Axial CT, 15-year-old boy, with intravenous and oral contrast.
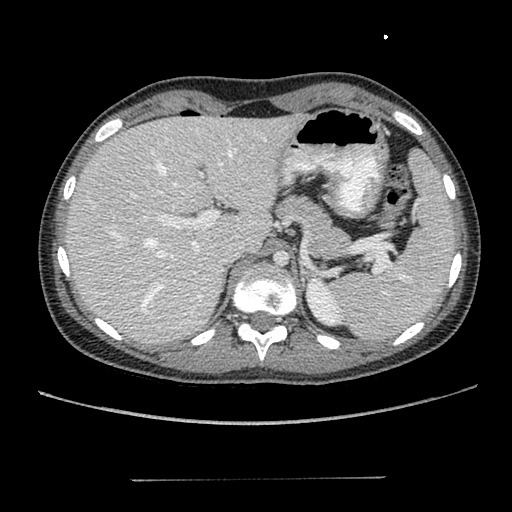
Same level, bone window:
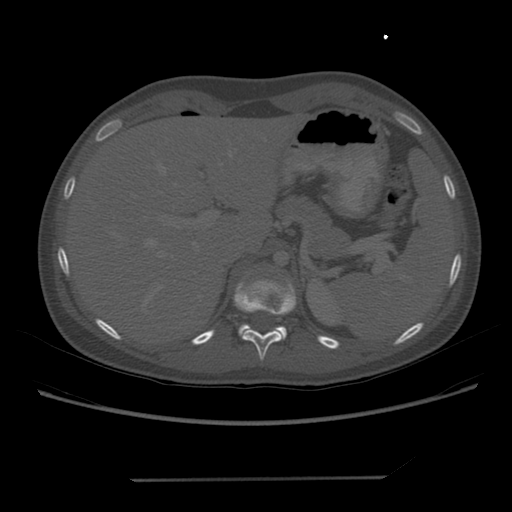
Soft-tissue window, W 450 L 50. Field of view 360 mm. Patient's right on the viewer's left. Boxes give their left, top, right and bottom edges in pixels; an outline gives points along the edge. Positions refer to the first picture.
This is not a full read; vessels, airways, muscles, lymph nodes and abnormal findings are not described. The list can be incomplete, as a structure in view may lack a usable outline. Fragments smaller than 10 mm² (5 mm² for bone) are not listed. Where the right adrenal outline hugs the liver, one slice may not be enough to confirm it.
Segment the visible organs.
Liver: outline (302, 113) (307, 113) (307, 117) (279, 150) (274, 201) (268, 210) (272, 222) (265, 240) (259, 249) (240, 257) (228, 267) (213, 311) (201, 330) (175, 343) (141, 343) (120, 332) (87, 306) (72, 276) (66, 228) (78, 179) (104, 142) (140, 124) (167, 117) (263, 119)
Spinal canal: outline (257, 310) (269, 312) (275, 316) (276, 320) (274, 325) (266, 331) (258, 331) (250, 321) (251, 315) (254, 311)
Pancreas: outline (290, 194) (300, 194) (310, 198) (326, 213) (335, 226) (348, 235) (350, 245) (343, 255) (326, 259) (315, 257) (309, 248) (309, 234) (306, 225) (296, 217) (279, 218) (276, 215) (276, 206)
Stomach: outline (328, 108) (369, 114) (385, 132) (389, 157) (381, 190) (373, 210) (360, 218) (344, 216) (327, 202) (328, 177) (321, 171) (300, 175) (287, 188) (278, 187) (279, 162) (284, 146) (312, 114)
Left adrenal gland: outline (298, 260) (309, 272) (318, 277) (309, 277) (306, 280) (302, 294) (300, 287)
Left kidney: outline (313, 279) (320, 280) (331, 296) (339, 314) (339, 323) (330, 326) (323, 324) (315, 317) (311, 311) (306, 298) (306, 287) (309, 281)
Spleen: outline (413, 148) (426, 153) (439, 172) (453, 214) (455, 251) (441, 294) (423, 317) (392, 337) (364, 339) (348, 327) (327, 285) (351, 274) (381, 274) (406, 248) (419, 224) (419, 195) (408, 163)
Large intestine: outline (395, 163) (401, 163) (405, 165) (409, 174) (412, 196) (404, 206) (398, 222) (391, 228) (385, 228) (379, 224) (379, 221) (382, 213) (382, 204) (386, 190) (386, 172) (388, 167)
Bones: outline (60, 248) (62, 248) (65, 251) (68, 260) (69, 273) (67, 274) (62, 270) (58, 261) (58, 250); left=64, top=178, right=75, bottom=198; outline (113, 120) (119, 120) (121, 122) (121, 125) (112, 134) (98, 141) (96, 139) (96, 134) (100, 128) (106, 123); outline (97, 319) (100, 319) (111, 326) (118, 333) (120, 338) (116, 339) (105, 332) (96, 323); left=192, top=330, right=213, bottom=344; outline (249, 271) (253, 272) (261, 280) (271, 280) (282, 287) (291, 286) (295, 296) (295, 305) (293, 308) (282, 314) (273, 314) (261, 309) (245, 311) (239, 308) (234, 301) (234, 295) (237, 287) (245, 280) (245, 275); outline (243, 324) (247, 324) (252, 329) (261, 334) (265, 334) (277, 326) (282, 326) (285, 328) (286, 335) (279, 341) (272, 342) (268, 346) (264, 356) (260, 358) (255, 345) (251, 341) (243, 339) (238, 332) (238, 329); outline (319, 336) (329, 336) (335, 339) (338, 342) (337, 347) (333, 349) (325, 347) (318, 340); outline (396, 112) (405, 114) (414, 120) (421, 129) (421, 132) (415, 133) (400, 123) (394, 115); outline (418, 322) (421, 322) (422, 326) (417, 333) (400, 343) (395, 342) (397, 338) (408, 328); left=444, top=176, right=455, bottom=198; outline (456, 255) (459, 255) (461, 259) (461, 265) (457, 277) (453, 283) (450, 284) (450, 268) (452, 261)
Skin surface: outline (310, 72) (358, 74) (391, 89) (434, 126) (457, 159) (473, 198) (481, 242) (475, 292) (457, 330) (433, 351) (404, 365) (324, 385) (180, 383) (119, 369) (76, 350) (61, 334) (46, 305) (38, 266) (38, 237) (52, 183) (81, 134) (113, 104) (161, 80) (182, 76) (279, 78)